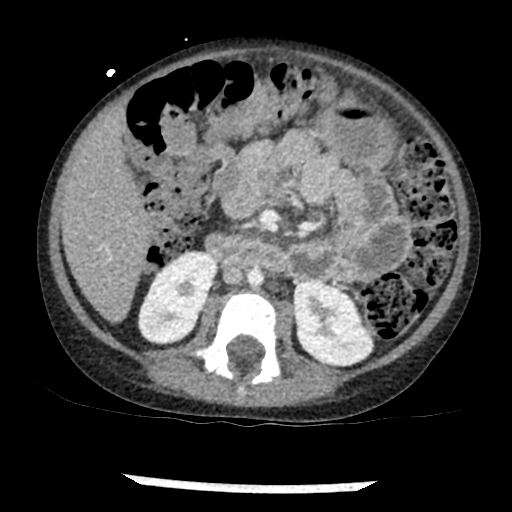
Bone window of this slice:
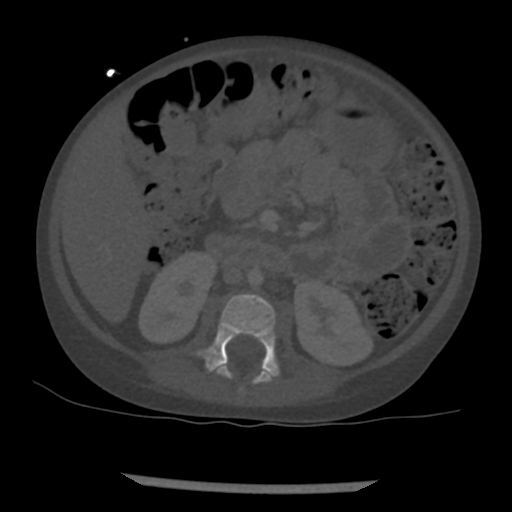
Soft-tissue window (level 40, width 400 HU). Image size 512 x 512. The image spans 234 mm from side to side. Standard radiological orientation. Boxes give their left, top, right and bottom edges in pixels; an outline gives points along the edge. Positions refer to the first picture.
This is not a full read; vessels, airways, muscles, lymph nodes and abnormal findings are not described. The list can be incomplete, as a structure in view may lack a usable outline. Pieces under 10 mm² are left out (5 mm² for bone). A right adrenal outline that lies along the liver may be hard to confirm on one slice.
Transverse CT slice, 3-year-old girl, with intravenous contrast.
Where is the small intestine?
Outline (206, 57) (251, 60) (259, 80) (257, 93) (238, 112) (224, 111) (216, 106) (208, 108) (199, 124) (195, 147) (162, 173) (147, 175) (138, 172) (128, 162) (121, 142) (121, 105) (124, 98) (143, 82); outline (298, 126) (313, 128) (324, 146) (346, 166) (359, 170) (381, 168) (384, 171) (398, 212) (409, 230) (407, 253) (398, 264) (355, 283) (338, 279) (293, 278) (286, 265) (287, 248) (291, 244) (324, 237) (333, 230) (337, 215) (332, 199) (324, 206) (305, 210) (286, 205) (267, 206) (243, 222) (224, 214) (221, 199) (213, 189) (214, 174) (223, 160) (219, 158) (213, 162) (213, 146) (228, 145) (237, 154) (252, 140) (270, 138) (277, 142) (291, 127); 57.5 cm².
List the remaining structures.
Liver: outline (116, 104) (119, 106) (121, 161) (147, 220) (149, 242) (127, 313) (118, 324) (113, 324) (88, 301) (73, 276) (62, 243) (61, 218) (74, 163) (94, 127); 25.5 cm²
Right kidney: outline (192, 250) (206, 252) (217, 265) (217, 272) (203, 306) (193, 328) (182, 339) (172, 343) (153, 343) (139, 331) (140, 306) (158, 273) (173, 259); 10.4 cm²
Large intestine: outline (280, 60) (308, 61) (327, 66) (339, 84) (337, 97) (321, 107) (313, 103) (306, 115) (292, 117) (281, 131) (273, 135) (262, 135) (258, 130) (241, 141) (214, 144) (210, 148) (213, 205) (199, 238) (191, 248) (170, 259) (155, 274) (144, 275) (142, 270) (152, 234) (139, 197) (142, 180) (163, 175) (179, 160) (205, 144) (203, 135) (210, 125) (206, 118) (208, 110) (216, 108) (228, 114) (238, 114) (250, 106) (266, 81) (269, 66); outline (415, 135) (431, 138) (445, 159) (447, 180) (458, 214) (459, 243) (447, 277) (417, 321) (399, 338) (379, 341) (364, 321) (354, 290) (359, 284) (397, 267) (410, 251) (410, 225) (400, 209) (390, 180) (389, 165) (401, 143); 49.0 cm²
Duodenum: left=204, top=232, right=285, bottom=272; 4.6 cm²
Left kidney: outline (305, 281) (321, 281) (334, 286) (353, 301) (361, 323) (374, 344) (363, 360) (351, 365) (334, 366) (316, 359) (301, 345) (297, 334) (293, 292) (298, 283); 10.5 cm²
Stomach: outline (342, 99) (367, 102) (375, 106) (387, 119) (393, 132) (394, 144) (390, 156) (384, 163) (370, 168) (354, 167) (340, 159) (326, 145) (321, 132) (322, 114) (330, 105); 8.3 cm²
Bones: outline (247, 293) (263, 298) (272, 307) (275, 315) (274, 353) (279, 373) (266, 382) (252, 382) (262, 370) (261, 364) (266, 352) (264, 345) (251, 334) (239, 333) (226, 344) (228, 358) (226, 366) (232, 375) (230, 378) (217, 373) (215, 369) (209, 371) (205, 365) (206, 360) (197, 353) (205, 350) (214, 342) (222, 312) (231, 297)
Skin surface: outline (254, 36) (299, 39) (330, 46) (356, 56) (392, 77) (411, 92) (444, 129) (465, 164) (477, 199) (480, 221) (477, 272) (467, 305) (451, 335) (419, 377) (397, 396) (369, 411) (332, 423) (278, 425) (231, 417) (167, 413) (130, 403) (99, 386) (73, 362) (52, 327) (40, 287) (36, 238) (44, 187) (60, 150) (83, 117) (115, 85) (182, 51) (217, 40)